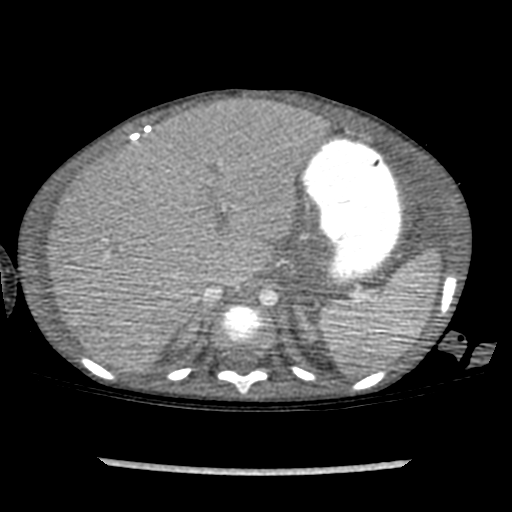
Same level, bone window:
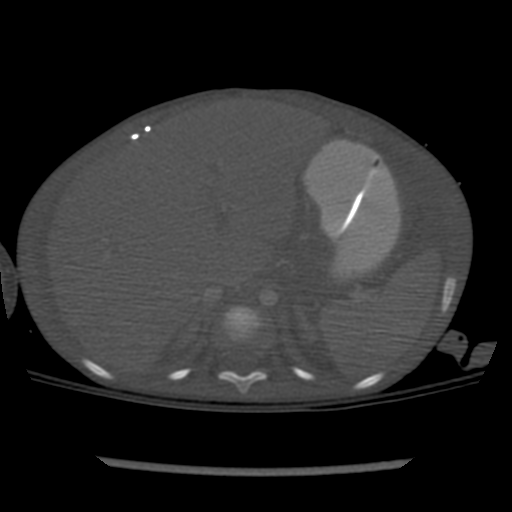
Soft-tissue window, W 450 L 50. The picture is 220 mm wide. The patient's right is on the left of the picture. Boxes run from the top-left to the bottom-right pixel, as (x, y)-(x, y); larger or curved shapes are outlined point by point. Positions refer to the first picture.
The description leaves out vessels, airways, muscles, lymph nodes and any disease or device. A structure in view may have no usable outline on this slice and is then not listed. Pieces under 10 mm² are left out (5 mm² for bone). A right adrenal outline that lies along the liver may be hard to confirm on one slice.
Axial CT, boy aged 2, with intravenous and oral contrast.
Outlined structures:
[{"structure": "vertebral canal", "location": ["outline (244, 344) (254, 348) (257, 351) (259, 359) (255, 367) (250, 372) (245, 375) (240, 375) (236, 373) (228, 365) (225, 359) (225, 355) (233, 346)"]},
{"structure": "liver", "location": ["outline (228, 98) (288, 104) (322, 116) (333, 124) (297, 171) (297, 208) (293, 226) (278, 243) (271, 264) (257, 275) (238, 285) (210, 283) (203, 288) (195, 309) (153, 369) (131, 372) (106, 365) (75, 340) (56, 305) (46, 260) (46, 242) (56, 204) (78, 171) (94, 158) (143, 137) (179, 112)"]},
{"structure": "spleen", "location": ["outline (432, 247) (441, 255) (441, 272) (433, 306) (421, 332) (398, 358) (385, 367) (363, 377) (352, 379) (346, 376) (334, 362) (320, 331) (321, 308) (333, 302) (362, 302) (376, 297) (395, 271) (419, 252)"]},
{"structure": "stomach", "location": ["outline (335, 134) (366, 140) (385, 155) (397, 176) (407, 207) (405, 231) (394, 256) (371, 277) (351, 283) (338, 283) (324, 275) (329, 242) (320, 233) (316, 211) (300, 181) (302, 167) (311, 153) (323, 140)"]},
{"structure": "right adrenal", "location": ["(175, 311)-(202, 349)"]},
{"structure": "left adrenal", "location": ["outline (295, 299) (299, 300) (304, 306) (318, 335) (317, 342) (309, 351) (304, 347) (297, 331) (293, 307) (293, 301)"]},
{"structure": "bone", "location": ["(82, 359)-(112, 379)", "(168, 368)-(190, 380)", "outline (257, 370) (264, 372) (266, 377) (264, 379) (259, 379) (252, 382) (244, 392) (242, 392) (233, 382) (220, 379) (218, 377) (218, 375) (223, 371) (232, 371) (240, 376) (246, 376) (251, 372)", "outline (237, 306) (247, 307) (255, 311) (257, 313) (257, 316) (260, 318) (258, 321) (262, 325) (253, 328) (252, 333) (249, 334) (248, 337) (239, 337) (233, 339) (228, 333) (230, 330) (224, 326) (224, 314) (228, 312) (232, 307)", "(292, 367)-(314, 380)", "(354, 372)-(383, 389)", "(441, 277)-(455, 312)"]},
{"structure": "body surface (skin)", "location": ["outline (230, 88) (309, 92) (368, 112) (422, 146) (455, 181) (471, 224) (471, 257) (465, 283) (455, 313) (430, 354) (388, 389) (359, 393) (350, 400) (165, 400) (150, 393) (103, 385) (70, 364) (42, 334) (21, 290) (15, 295) (12, 310) (7, 311) (1, 273) (17, 264) (17, 236) (22, 219) (30, 201) (48, 177) (89, 142) (139, 112) (184, 96)"]}]